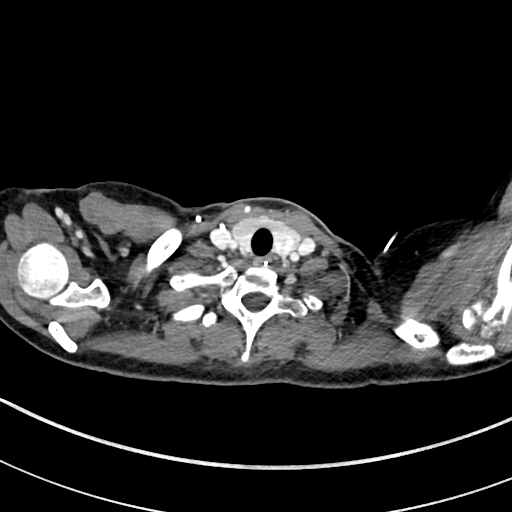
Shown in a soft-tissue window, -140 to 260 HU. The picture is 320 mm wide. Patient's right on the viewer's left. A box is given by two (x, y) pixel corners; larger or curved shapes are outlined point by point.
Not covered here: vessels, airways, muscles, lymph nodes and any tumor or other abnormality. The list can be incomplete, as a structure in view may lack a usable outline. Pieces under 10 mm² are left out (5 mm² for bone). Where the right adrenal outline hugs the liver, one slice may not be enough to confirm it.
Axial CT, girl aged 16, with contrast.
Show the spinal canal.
At (243, 292)-(266, 310).
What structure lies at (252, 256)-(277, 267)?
Esophagus.
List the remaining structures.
Skeleton: outline (39, 244) (52, 246) (65, 260) (67, 281) (63, 285) (62, 291) (72, 282) (81, 288) (86, 288) (95, 280) (99, 280) (107, 290) (108, 303) (103, 307) (95, 305) (69, 307) (53, 304) (51, 296) (40, 297) (28, 293) (20, 282) (16, 265) (31, 248); outline (51, 322) (58, 323) (62, 327) (67, 336) (75, 344) (76, 348) (73, 351) (65, 349) (50, 333) (48, 327); outline (170, 229) (178, 231) (181, 236) (178, 246) (161, 263) (151, 269) (148, 269) (147, 262) (150, 248) (161, 235); outline (227, 266) (230, 266) (237, 276) (243, 276) (248, 282) (261, 287) (266, 287) (268, 282) (257, 275) (246, 272) (250, 268) (265, 267) (275, 274) (277, 292) (282, 297) (293, 298) (304, 303) (307, 298) (312, 296) (319, 300) (321, 305) (316, 309) (308, 307) (300, 317) (296, 317) (288, 311) (271, 315) (256, 330) (248, 349) (248, 356) (244, 360) (242, 356) (247, 349) (246, 331) (240, 320) (222, 303) (222, 296) (234, 286) (236, 280) (232, 278) (225, 285) (204, 283) (182, 290) (175, 289) (170, 283) (173, 277) (185, 274) (213, 276) (222, 272) with a hole (256, 290) (270, 295) (272, 299) (261, 311) (253, 313) (248, 311) (240, 300) (245, 293); (175, 305)-(202, 321); (203, 313)-(215, 325); (396, 318)-(437, 347); (447, 344)-(493, 363); (463, 310)-(473, 327); (474, 304)-(481, 313); outline (510, 247) (510, 312) (505, 322) (500, 327) (497, 328) (489, 337) (483, 337) (482, 332) (487, 323) (484, 319) (483, 313) (492, 305) (497, 294) (498, 275) (500, 267)
Outer skin contour: outline (509, 172) (511, 360) (484, 373) (446, 381) (354, 389) (317, 389) (282, 382) (200, 385) (147, 381) (93, 371) (55, 359) (25, 341) (0, 320) (1, 188) (69, 189) (92, 182) (125, 182) (189, 206) (270, 196) (298, 204) (345, 240) (372, 253) (419, 226) (475, 216)